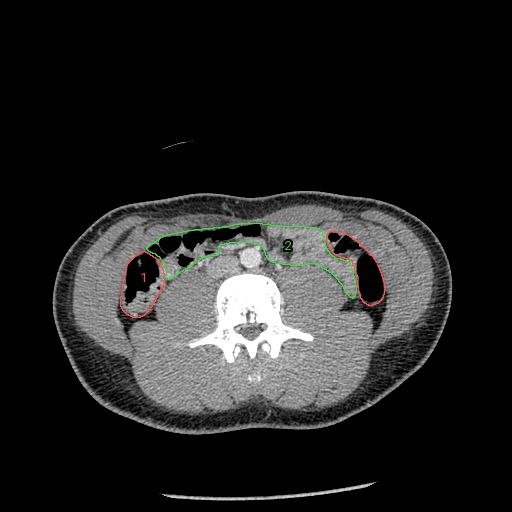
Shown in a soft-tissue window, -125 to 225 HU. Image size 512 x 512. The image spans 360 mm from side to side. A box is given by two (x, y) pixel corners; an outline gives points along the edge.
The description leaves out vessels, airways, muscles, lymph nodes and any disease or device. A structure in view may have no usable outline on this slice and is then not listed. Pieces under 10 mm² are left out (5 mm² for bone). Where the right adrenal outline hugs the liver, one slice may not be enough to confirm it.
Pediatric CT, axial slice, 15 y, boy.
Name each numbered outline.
1: large intestine
2: small intestine
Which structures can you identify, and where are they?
[{"structure": "small intestine", "location": ["outline (248, 222) (319, 228) (329, 252) (350, 263) (356, 285) (355, 296) (350, 297) (338, 280) (317, 264) (272, 262) (256, 243) (240, 241) (221, 244) (217, 255) (203, 257) (169, 279) (160, 258) (146, 249) (167, 234)"]},
{"structure": "large intestine", "location": ["outline (142, 251) (149, 253) (160, 262) (164, 273) (164, 282) (150, 309) (140, 317) (132, 317) (122, 310) (120, 306) (120, 296) (126, 265) (136, 254)", "outline (329, 231) (341, 232) (351, 236) (373, 256) (380, 269) (385, 287) (383, 297) (378, 303) (368, 305) (362, 301) (358, 292) (352, 261) (340, 257) (331, 251) (326, 241) (326, 234)"]},
{"structure": "bones", "location": ["outline (241, 274) (257, 274) (269, 278) (280, 295) (279, 315) (282, 323) (309, 334) (312, 338) (307, 341) (296, 337) (286, 339) (275, 357) (264, 349) (264, 341) (258, 344) (252, 357) (247, 348) (238, 343) (236, 345) (239, 351) (232, 361) (228, 361) (224, 352) (215, 344) (202, 343) (191, 346) (191, 343) (216, 329) (218, 290) (227, 279) with a hole (248, 309) (255, 312) (258, 322) (267, 325) (251, 341) (233, 329) (245, 321) (245, 312)"]},
{"structure": "skin surface", "location": ["outline (299, 190) (360, 196) (393, 204) (422, 221) (438, 239) (451, 272) (451, 302) (435, 347) (412, 375) (366, 409) (332, 425) (313, 429) (250, 427) (218, 433) (176, 433) (124, 417) (91, 396) (70, 364) (52, 310) (54, 282) (60, 264) (72, 244) (90, 225) (109, 211) (136, 202) (198, 193) (253, 198)"]}]